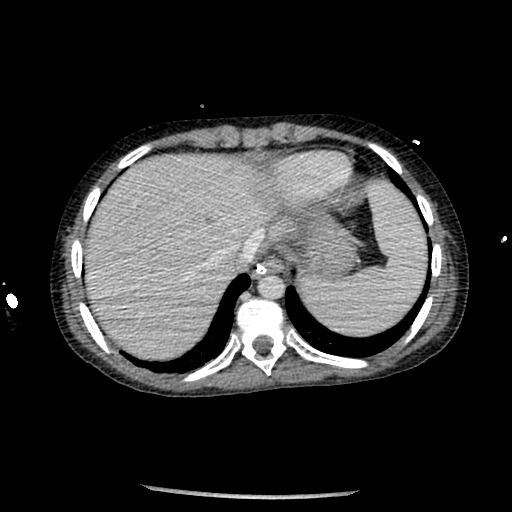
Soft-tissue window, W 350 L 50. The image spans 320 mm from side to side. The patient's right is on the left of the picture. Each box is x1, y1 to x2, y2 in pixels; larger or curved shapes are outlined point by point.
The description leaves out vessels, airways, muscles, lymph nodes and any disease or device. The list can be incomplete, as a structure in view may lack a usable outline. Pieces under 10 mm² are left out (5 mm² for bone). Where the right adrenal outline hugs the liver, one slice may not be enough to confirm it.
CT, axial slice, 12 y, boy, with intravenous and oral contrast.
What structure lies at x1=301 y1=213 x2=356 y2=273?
Stomach.
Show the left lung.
Outline [288, 287, 294, 290, 301, 305, 318, 324, 330, 332, 346, 338, 370, 338, 386, 332, 400, 323, 421, 297, 422, 300, 409, 326, 384, 349, 370, 355, 339, 355, 318, 349, 306, 340, 296, 328, 286, 309, 286, 291]; x1=391 y1=172 x2=407 y2=191.
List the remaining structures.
- Spinal canal: x1=254 y1=335 x2=272 y2=351
- Right lung: outline [242, 274, 248, 276, 249, 284, 235, 300, 233, 320, 227, 339, 222, 349, 215, 356, 204, 359, 200, 365, 185, 371, 155, 371, 143, 364, 178, 360, 190, 352, 206, 336, 226, 290]
- Heart: outline [318, 145, 332, 145, 353, 151, 369, 163, 371, 170, 358, 203, 319, 209, 296, 220, 277, 203, 267, 166, 278, 154]
- Esophagus: x1=249 y1=256 x2=285 y2=279
- Liver: outline [168, 154, 229, 157, 263, 170, 274, 205, 294, 223, 294, 230, 267, 245, 233, 275, 223, 288, 205, 330, 189, 348, 169, 357, 146, 358, 119, 346, 100, 323, 87, 288, 85, 250, 92, 220, 114, 182, 140, 162]
- Spleen: outline [375, 176, 392, 183, 411, 203, 421, 222, 427, 243, 425, 278, 413, 304, 391, 327, 372, 335, 347, 336, 319, 322, 306, 308, 295, 284, 306, 277, 346, 278, 365, 268, 387, 263, 388, 258, 381, 252, 376, 239, 367, 194, 368, 185]
- Bones: x1=71 y1=241 x2=82 y2=276; outline [80, 304, 83, 304, 90, 313, 101, 333, 107, 351, 98, 344, 87, 328, 80, 312]; outline [96, 188, 99, 190, 97, 201, 90, 215, 87, 219, 84, 219, 83, 212, 86, 200, 91, 192]; outline [143, 146, 146, 146, 148, 148, 143, 154, 128, 165, 123, 167, 118, 166, 127, 155]; outline [232, 335, 235, 335, 239, 343, 239, 346, 234, 352, 228, 364, 198, 379, 186, 380, 186, 378, 191, 374, 216, 359, 227, 347, 232, 338]; outline [251, 300, 272, 302, 281, 310, 279, 329, 283, 335, 281, 342, 285, 346, 285, 349, 274, 362, 269, 375, 242, 353, 244, 348, 242, 341, 244, 330, 238, 322, 238, 312, 245, 303] with a hole [260, 334, 268, 335, 274, 344, 271, 349, 272, 356, 265, 360, 257, 360, 254, 357, 255, 351, 251, 346, 252, 341]; outline [291, 330, 293, 330, 301, 340, 320, 352, 343, 358, 361, 360, 365, 363, 365, 365, 357, 368, 346, 368, 308, 359, 301, 355, 292, 345, 288, 343, 287, 336]; outline [370, 144, 373, 144, 381, 148, 391, 155, 399, 164, 401, 172, 396, 171, 389, 165, 370, 146]; outline [430, 297, 432, 301, 425, 319, 414, 335, 408, 341, 406, 341, 406, 339, 411, 333, 412, 325, 416, 317, 426, 300]; x1=417 y1=195 x2=433 y2=224; x1=432 y1=244 x2=441 y2=275
- Skin surface: outline [311, 113, 359, 118, 393, 134, 414, 149, 445, 190, 463, 232, 469, 267, 465, 309, 447, 344, 421, 364, 378, 379, 211, 397, 170, 397, 138, 391, 114, 381, 81, 358, 64, 339, 56, 322, 50, 295, 50, 266, 62, 213, 88, 169, 116, 142, 154, 124, 192, 118]